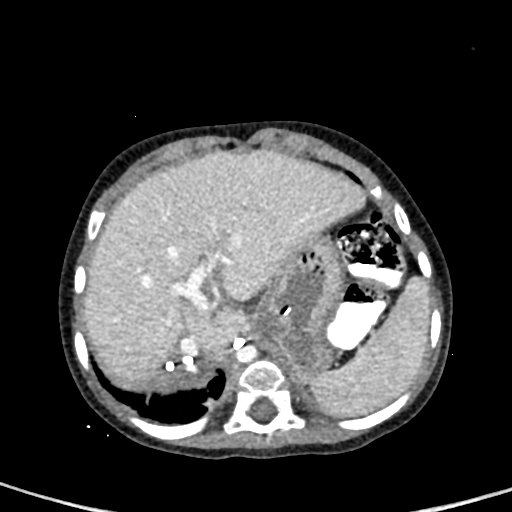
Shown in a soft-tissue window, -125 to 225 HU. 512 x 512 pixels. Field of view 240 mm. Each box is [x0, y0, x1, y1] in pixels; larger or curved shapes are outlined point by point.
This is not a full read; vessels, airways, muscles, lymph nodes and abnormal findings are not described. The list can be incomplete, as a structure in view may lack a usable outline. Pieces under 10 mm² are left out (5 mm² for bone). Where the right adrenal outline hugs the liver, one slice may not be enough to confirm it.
Pediatric CT, axial slice, 3 y, male, with contrast.
Outlined structures:
Vertebral canal: [250, 397, 276, 423]. Right lung: outline 99,373 112,388 122,393 127,392 141,396 143,398 143,403 147,407 150,404 151,399 154,397 166,398 175,396 180,392 185,392 190,395 193,391 202,390 205,393 205,398 200,404 204,408 204,411 196,418 183,423 179,421 161,421 148,417 143,415 136,407 124,402 109,390 101,380; [208, 377, 223, 397]; area 4.7 cm². The liver is at outline 264,149 343,174 365,194 363,207 301,241 258,290 244,301 237,301 226,293 222,270 210,256 192,270 187,283 180,281 171,286 173,297 191,302 205,319 225,306 249,319 249,330 240,331 235,336 221,360 210,362 194,339 182,335 159,370 149,379 133,381 111,371 92,343 85,317 85,295 98,242 120,203 142,182 192,160 217,152 240,155; area 79.4 cm². Spleen: outline 414,275 420,276 426,284 429,312 425,350 415,378 393,401 371,413 344,417 326,412 313,396 313,382 353,358 385,322 406,283; area 18.0 cm². Stomach: outline 318,235 327,239 335,253 341,272 341,286 321,331 323,345 332,356 331,365 315,377 302,378 293,372 276,344 282,323 268,312 267,306 279,266 302,244; area 15.9 cm². The large bowel is at outline 373,208 382,211 396,227 403,244 407,274 402,286 390,292 389,305 360,344 351,351 340,351 324,338 344,283 342,263 334,244 334,230 341,224 363,218; area 16.4 cm². The bone is at [75, 267, 85, 292]; [75, 332, 87, 367]; [89, 211, 104, 238]; outline 134,418 149,424 159,426 181,426 196,422 204,418 205,421 201,428 191,435 176,439 164,439 144,431 132,421 132,419; outline 258,361 268,361 280,371 283,380 276,390 286,390 289,393 291,412 303,421 302,427 277,428 270,433 258,433 250,430 228,433 225,430 224,426 234,414 239,392 248,390 240,384 240,377 250,365 with a hole 260,394 269,396 279,409 279,413 267,425 257,424 244,413 254,398; outline 405,395 407,396 407,398 395,412 374,425 361,429 350,429 343,427 340,424 345,421 364,418 378,412; [395, 205, 409, 233]; [418, 252, 430, 276]; [431, 311, 440, 346]. Body surface (skin): outline 267,120 314,123 352,137 376,154 409,192 441,248 450,277 451,333 443,371 433,393 412,418 352,451 274,459 210,460 152,449 128,438 102,419 84,398 71,374 62,346 58,316 60,275 68,241 98,176 128,147 179,128.